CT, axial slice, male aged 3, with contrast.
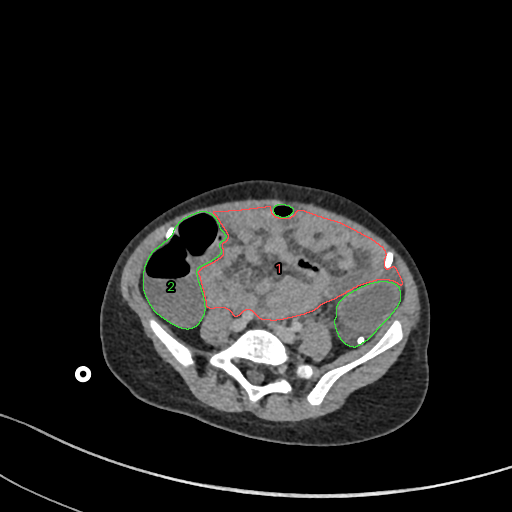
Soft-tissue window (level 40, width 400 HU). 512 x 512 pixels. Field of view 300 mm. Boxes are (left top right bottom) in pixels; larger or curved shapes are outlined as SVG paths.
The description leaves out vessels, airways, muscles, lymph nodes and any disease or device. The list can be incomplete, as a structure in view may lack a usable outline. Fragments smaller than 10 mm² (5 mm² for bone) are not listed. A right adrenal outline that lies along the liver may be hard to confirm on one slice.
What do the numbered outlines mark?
1: small intestine
2: large intestine
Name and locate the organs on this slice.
The large intestine is at outline M199 211L211 213L226 237L219 244L221 253L196 271L205 310L199 323L186 329L170 323L153 310L143 290V271L151 252L172 234L178 222Z; (273 204 293 217); outline M378 281L396 284L400 290V301L390 316L367 340L355 347L349 346L340 339L335 328L336 306L345 295L353 290Z. The small intestine is at outline M265 206H270L271 212L279 218H289L297 210H304L340 222L371 238L383 247L386 253L384 266L387 269L394 266L402 284L388 279L370 281L312 311L276 320L261 319L249 309L234 316L224 307H207L198 271L223 254L222 243L228 237L213 211Z. The bones are at outline M152 322H155L167 334L187 349L191 357L190 363L185 365L174 356L154 332L151 326Z; outline M251 330H264L277 338L285 351V359L281 363L271 364L234 356L230 360L231 363L254 386H266L285 381L289 385V390L285 392L272 391L252 400L245 388L232 375L212 363L211 359L216 354L226 350Z; (300 366 311 376); outline M395 322H398L401 327V338L396 343L365 361L355 365L339 376L330 386L322 400L318 404H312L308 400V396L326 373L358 360L383 337Z. Skin surface at outline M248 180L281 181L344 196L375 216L413 259L429 302L428 384L418 410L397 429L373 439L331 448H308L253 439L142 401L106 364L100 338V312L108 280L127 244L147 224L174 206L208 190Z.